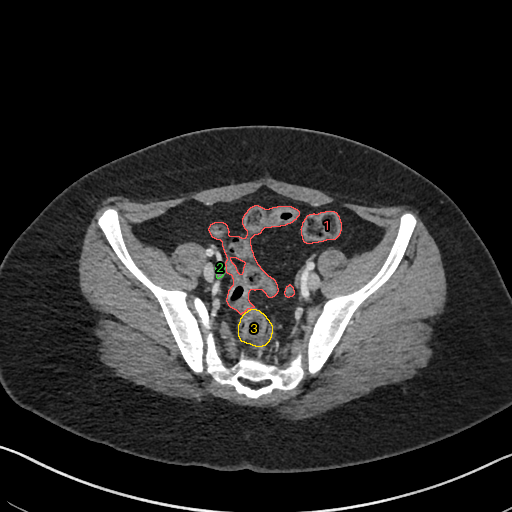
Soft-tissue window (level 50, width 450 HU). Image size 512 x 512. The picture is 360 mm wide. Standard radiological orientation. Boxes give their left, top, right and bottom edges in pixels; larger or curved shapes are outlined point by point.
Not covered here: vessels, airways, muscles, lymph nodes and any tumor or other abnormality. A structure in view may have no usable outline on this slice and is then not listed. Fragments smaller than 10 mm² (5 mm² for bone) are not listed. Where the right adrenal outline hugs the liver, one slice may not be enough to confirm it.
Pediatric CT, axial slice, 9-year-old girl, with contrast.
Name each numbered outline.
1: large intestine
2: gonad (ovary)
3: rectum
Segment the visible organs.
| Organ or tissue | Where |
|---|---|
| Large intestine | outline (254, 205) (265, 209) (291, 206) (299, 211) (299, 215) (285, 225) (265, 227) (250, 239) (257, 263) (275, 280) (278, 291) (274, 296) (268, 297) (261, 289) (251, 289) (248, 299) (254, 307) (240, 314) (226, 301) (233, 279) (226, 272) (227, 258) (222, 242) (212, 237) (208, 228) (214, 222) (223, 222) (227, 225) (230, 236) (244, 238) (247, 231) (242, 224) (242, 218) with a hole (231, 257) (245, 263) (241, 274) (231, 261); left=284, top=284, right=294, bottom=297; left=300, top=211, right=341, bottom=243 |
| Gonad (ovary) | left=215, top=262, right=224, bottom=278 |
| Rectum | left=238, top=309, right=272, bottom=346 |
| Skeleton | outline (109, 209) (117, 213) (124, 245) (136, 267) (154, 285) (162, 289) (185, 293) (187, 308) (196, 320) (201, 336) (201, 371) (192, 369) (185, 360) (163, 314) (162, 307) (153, 292) (126, 267) (108, 241) (98, 221); outline (197, 298) (202, 302) (207, 311) (209, 326) (208, 327) (204, 325) (202, 319) (195, 308) (194, 301); outline (209, 334) (211, 334) (213, 339) (217, 356) (228, 372) (219, 372) (217, 375) (220, 379) (226, 380) (235, 375) (241, 368) (239, 362) (243, 359) (258, 362) (268, 367) (274, 367) (270, 373) (272, 375) (278, 375) (282, 379) (282, 385) (287, 386) (292, 381) (292, 378) (289, 375) (286, 376) (285, 374) (280, 373) (280, 371) (289, 368) (292, 362) (300, 356) (300, 367) (303, 374) (296, 385) (290, 389) (275, 387) (270, 392) (257, 397) (248, 397) (244, 393) (239, 393) (233, 385) (221, 383) (216, 380) (214, 377) (216, 373) (214, 371) (211, 373) (208, 371) (209, 366) (206, 361) (206, 355) (208, 352) (207, 338) with a hole (239, 375) (254, 380) (269, 378) (272, 383) (269, 386) (258, 390) (251, 390) (237, 381); outline (405, 214) (413, 216) (415, 225) (397, 267) (356, 308) (325, 361) (319, 369) (311, 372) (309, 370) (308, 344) (325, 304) (335, 297) (348, 295) (361, 289) (378, 273) (389, 255) (397, 237) (400, 220) |
| Outer skin contour | outline (230, 126) (285, 126) (347, 138) (395, 158) (444, 192) (474, 229) (510, 290) (511, 406) (449, 439) (399, 457) (335, 471) (268, 475) (245, 469) (217, 471) (191, 465) (164, 465) (132, 457) (55, 427) (22, 408) (1, 389) (0, 263) (18, 237) (62, 191) (93, 170) (169, 138) |